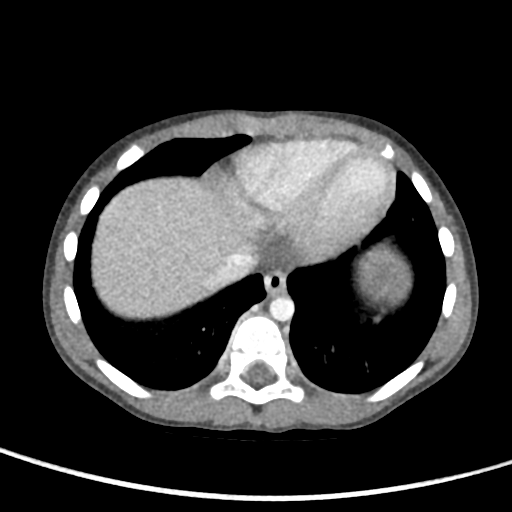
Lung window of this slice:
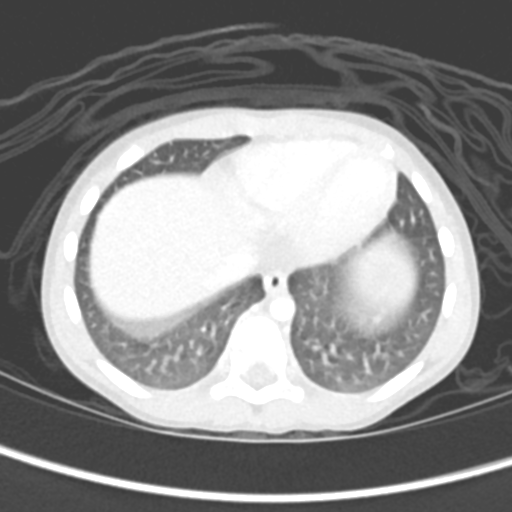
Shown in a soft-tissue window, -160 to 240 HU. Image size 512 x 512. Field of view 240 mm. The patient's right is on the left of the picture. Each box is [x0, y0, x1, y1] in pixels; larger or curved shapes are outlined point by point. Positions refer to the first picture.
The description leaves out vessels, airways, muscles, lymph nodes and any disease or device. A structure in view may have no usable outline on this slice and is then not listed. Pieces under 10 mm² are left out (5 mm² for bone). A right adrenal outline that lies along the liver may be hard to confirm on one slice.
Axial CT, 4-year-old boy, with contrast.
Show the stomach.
At [358, 245, 410, 305]; 5.3 cm².
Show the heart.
Outline 289,138 353,142 383,157 394,171 393,195 379,219 356,242 320,261 294,263 270,252 247,229 222,191 222,169 230,157 251,146; 36.4 cm².
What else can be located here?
Spinal canal: [246, 363, 270, 385]
Right lung: outline 239,134 247,136 248,142 218,158 199,174 162,174 130,183 118,190 97,215 89,253 90,285 105,312 117,325 134,335 156,336 198,305 250,276 258,274 263,282 264,297 239,315 225,347 206,375 177,389 144,385 113,365 100,352 86,329 74,290 74,266 80,234 106,187 122,171 159,145 178,138 229,138; 31.5 cm²
Left lung: outline 400,173 406,176 425,203 437,233 445,266 441,308 429,338 405,368 364,391 328,389 305,374 292,349 290,327 296,304 288,290 288,277 300,268 335,265 344,260 345,309 351,320 367,332 380,330 395,320 414,294 414,261 405,243 394,232 369,240 396,200; 34.1 cm²
Esophagus: [264, 270, 284, 295]
Liver: outline 158,179 188,179 216,186 258,250 254,253 231,253 221,259 203,281 208,293 192,303 160,315 125,316 109,308 96,289 92,264 96,231 104,210 119,193 132,185; 35.6 cm²
Bones: [63, 232, 77, 260]; [64, 287, 79, 322]; [80, 187, 98, 213]; outline 98,360 107,363 125,375 135,384 147,392 149,395 146,397 134,396 119,387 101,370 97,363; [117, 146, 143, 169]; outline 257,316 267,318 276,325 285,348 284,376 292,386 302,390 303,396 300,401 277,397 263,403 253,403 236,395 225,395 216,399 210,393 214,386 225,381 230,374 230,354 234,350 231,346 231,338 235,328 248,318 with a hole 255,359 262,359 269,364 280,378 276,383 257,391 238,377; outline 419,362 421,362 422,364 419,371 406,384 383,399 375,401 370,400 370,398 389,381; [381, 145, 393, 158]; [412, 172, 431, 201]; [438, 227, 454, 256]; [443, 284, 456, 316]
Skin surface: outline 209,109 325,110 356,114 391,128 420,153 459,210 477,273 478,303 473,333 462,356 445,375 384,416 361,427 256,433 171,427 146,421 88,385 68,367 50,338 42,300 48,246 68,194 89,165 122,137 159,120